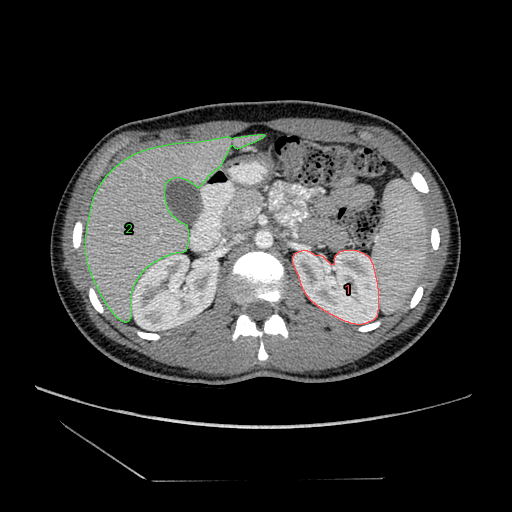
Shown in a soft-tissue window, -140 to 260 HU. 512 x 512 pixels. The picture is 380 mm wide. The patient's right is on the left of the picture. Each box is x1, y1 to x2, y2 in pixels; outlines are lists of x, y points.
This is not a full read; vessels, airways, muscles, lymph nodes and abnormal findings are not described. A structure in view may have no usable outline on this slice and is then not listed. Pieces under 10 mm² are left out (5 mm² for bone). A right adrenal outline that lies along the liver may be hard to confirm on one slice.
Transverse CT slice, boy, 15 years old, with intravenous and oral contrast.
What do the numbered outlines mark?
1: left kidney
2: liver
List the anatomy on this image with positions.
Liver: outline [257, 134, 265, 135, 237, 149, 232, 145, 221, 165, 198, 188, 179, 177, 165, 184, 164, 198, 168, 210, 187, 225, 187, 248, 149, 265, 133, 286, 129, 320, 124, 322, 117, 318, 101, 297, 85, 254, 85, 234, 92, 199, 105, 176, 124, 159, 148, 148]
Right kidney: outline [175, 254, 186, 256, 191, 267, 208, 260, 219, 262, 213, 299, 195, 316, 179, 325, 158, 331, 145, 329, 137, 324, 133, 316, 134, 288, 150, 265]
Gallbladder: x1=166 y1=180 x2=203 y2=223
Duodenum: outline [219, 170, 224, 172, 231, 182, 233, 194, 222, 211, 220, 233, 217, 243, 209, 251, 199, 253, 194, 251, 190, 244, 190, 229, 204, 211, 204, 202, 200, 189, 205, 182]
Pancreas: x1=223 y1=189 x2=264 y2=234
Stomach: x1=225 y1=154 x2=274 y2=186
Spinal canal: x1=246 y1=301 x2=271 y2=320
Small intestine: outline [276, 180, 308, 186, 337, 186, 353, 180, 358, 185, 370, 184, 374, 194, 370, 199, 339, 210, 337, 219, 347, 232, 349, 243, 344, 248, 332, 249, 300, 241, 275, 220, 268, 208, 267, 192]
Large intestine: outline [282, 135, 294, 135, 324, 146, 339, 145, 350, 149, 366, 146, 385, 160, 386, 168, 381, 175, 375, 177, 354, 175, 346, 182, 333, 185, 295, 181, 282, 174, 280, 159, 269, 147, 277, 137]; x1=339 y1=199 x2=383 y2=249
Left kidney: outline [301, 250, 319, 254, 331, 264, 339, 251, 357, 250, 367, 255, 373, 264, 377, 281, 377, 316, 366, 323, 350, 323, 312, 302, 302, 289, 292, 263, 294, 253]
Spleen: outline [397, 178, 404, 180, 413, 189, 421, 203, 427, 225, 428, 246, 423, 272, 414, 290, 396, 311, 385, 314, 380, 310, 379, 281, 371, 254, 384, 218, 383, 196, 386, 184]
Skeleton: x1=72 y1=223 x2=81 y2=246; x1=90 y1=291 x2=102 y2=311; x1=139 y1=332 x2=157 y2=339; x1=234 y1=252 x2=282 y2=281; x1=234 y1=316 x2=259 y2=337; x1=258 y1=347 x2=266 y2=359; x1=260 y1=292 x2=278 y2=301; x1=264 y1=315 x2=287 y2=335; x1=360 y1=322 x2=378 y2=331; x1=410 y1=288 x2=422 y2=306; x1=412 y1=173 x2=427 y2=191; x1=431 y1=230 x2=439 y2=248
Outer skin contour: outline [270, 100, 322, 102, 375, 114, 395, 124, 416, 144, 445, 184, 459, 225, 457, 273, 444, 306, 426, 331, 394, 359, 372, 371, 340, 381, 299, 383, 277, 377, 256, 377, 227, 385, 198, 383, 188, 386, 187, 383, 146, 377, 114, 362, 75, 325, 54, 282, 50, 259, 52, 227, 70, 179, 93, 147, 121, 125, 197, 106]